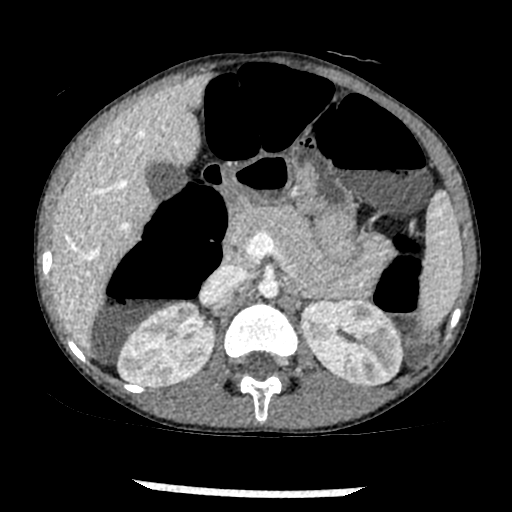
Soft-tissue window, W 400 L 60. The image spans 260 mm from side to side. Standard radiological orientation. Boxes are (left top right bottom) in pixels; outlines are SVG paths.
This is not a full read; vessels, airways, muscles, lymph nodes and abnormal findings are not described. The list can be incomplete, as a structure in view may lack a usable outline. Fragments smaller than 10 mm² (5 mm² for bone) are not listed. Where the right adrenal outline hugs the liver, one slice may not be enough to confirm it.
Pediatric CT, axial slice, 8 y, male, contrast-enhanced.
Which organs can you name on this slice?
Liver, large intestine, right kidney, gallbladder, duodenum, pancreas, stomach, spinal canal, small intestine, left adrenal gland, left kidney and spleen.
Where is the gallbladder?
Outline M151 159H164L172 161L181 167L186 175L185 182L182 186L162 199H154L147 191L144 183L143 168L146 162Z.
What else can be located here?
- Liver: outline M211 72L214 73L206 81L201 99L193 110L199 134L194 157L188 163H181L154 156L142 164L141 180L155 206L137 237L109 273L89 323V348L86 351L64 324L55 295L54 232L64 190L94 142L124 111L159 90Z
- Large intestine: outline M192 177L216 189L225 201L228 224L223 238L221 265L206 278L194 299L167 303L142 318L126 335L114 362L104 363L95 359L89 345L90 327L114 268L138 239L158 204L176 194Z; outline M251 60L274 61L317 72L329 77L341 90L360 92L398 116L413 132L425 153L432 184L427 202L406 216L372 209L344 189L308 132L279 152H263L238 161H225L213 155L206 146L203 131L206 86L214 76Z; outline M397 231L409 234L421 245L422 279L417 316L419 327L424 332L435 329L439 332L436 352L426 363L416 368L406 362L402 341L393 321L372 301L381 273L396 255L391 239Z
- Right kidney: outline M179 303H190L197 307L198 314L193 322L195 326H211L215 331L214 344L207 361L192 375L169 385L146 386L123 379L118 373L117 363L129 335L153 313Z
- Duodenum: outline M212 162L219 163L223 167L229 181L241 194L239 205L232 216L230 214L229 207L224 194L218 188L208 184L202 178V169L207 164Z; outline M230 235L234 237L245 250V257L239 262L230 263L225 258L224 243L225 239Z
- Pancreas: outline M263 206L293 207L308 221L321 252L339 264L356 260L369 234L384 236L393 254L380 271L371 293L353 298L321 297L301 286L265 232H257L244 245L229 231V225L241 211Z
- Stomach: outline M269 154L284 156L289 165L291 178L289 194L287 201L282 203H269L252 197L240 189L231 177V172L238 166Z; outline M329 211L348 212L354 219L357 250L353 258L348 261H336L330 258L323 252L318 244L316 225L320 216Z
- Spinal canal: outline M253 352L267 353L275 360V369L266 378L256 379L251 377L244 371L242 366L243 360L248 354Z
- Small intestine: outline M307 135L310 137L318 156L329 166L338 184L352 199L356 214L347 209L331 208L314 216L301 212L296 206V182L292 152L295 146Z
- Left adrenal gland: (301 291 314 298)
- Left kidney: outline M344 300L374 306L393 325L401 343L402 358L397 372L387 381L362 384L344 379L321 363L311 350L301 326L303 310L313 302Z
- Spleen: outline M440 189L447 193L453 208L461 243L462 276L447 315L436 326L425 330L420 325V309L425 268L426 220L430 202Z
- Skeleton: (42 251 52 274); (68 341 85 361); (124 383 143 392); outline M257 304L270 306L285 316L297 339L293 353L280 356L264 349H253L237 357H232L226 352L224 347L225 337L232 321L241 311Z; outline M245 376H249L257 381L262 382L269 377L274 376L281 383V388L279 392L273 393L270 396L267 405V415L264 420L260 421L256 417L253 396L249 392H243L240 389V383Z; (451 309 459 326)
- Outer skin contour: outline M214 54L247 57L297 54L336 64L429 124L445 141L465 177L477 221L480 267L473 305L463 334L446 362L426 383L398 404L361 424L312 436L278 433L208 435L178 431L134 413L96 388L69 361L44 319L34 278V227L42 190L61 152L92 116L121 94L176 64Z